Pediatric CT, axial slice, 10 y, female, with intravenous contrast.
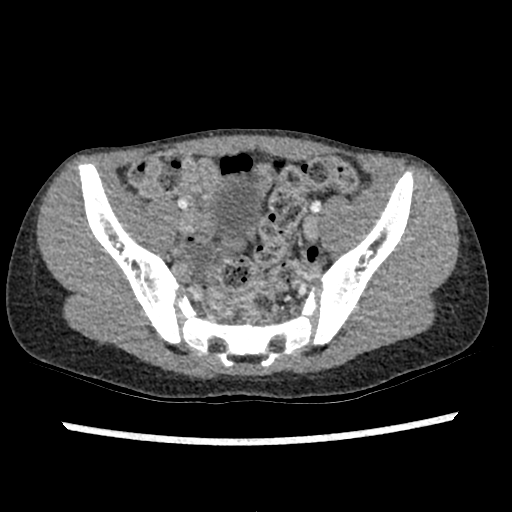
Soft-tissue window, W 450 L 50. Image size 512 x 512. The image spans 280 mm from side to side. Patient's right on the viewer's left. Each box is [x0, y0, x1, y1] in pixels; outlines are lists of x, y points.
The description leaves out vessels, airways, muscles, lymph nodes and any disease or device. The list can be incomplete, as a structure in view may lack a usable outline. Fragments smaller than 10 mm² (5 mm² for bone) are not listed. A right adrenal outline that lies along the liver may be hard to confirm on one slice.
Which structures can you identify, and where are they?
Small intestine: outline 244,150 288,159 276,174 265,200 260,189 246,177 222,183 206,196 205,207 212,215 219,234 227,240 244,238 249,248 247,251 228,251 214,255 205,269 203,283 197,283 173,251 198,222 190,202 179,198 177,194 194,177 199,157. The large intestine is at outline 171,148 181,148 193,156 194,171 192,177 184,186 173,193 151,199 143,197 128,180 130,167 147,154; outline 325,155 337,155 349,162 358,175 359,185 348,193 325,188 307,197 306,210 295,231 293,243 298,248 309,243 318,244 321,249 318,262 292,290 278,296 277,313 272,321 215,316 205,299 210,263 227,254 249,254 258,225 268,211 274,184 283,169 289,163. The urinary bladder is at outline 241,180 249,181 259,192 262,200 262,214 250,240 244,236 232,238 224,236 220,232 215,215 207,206 209,196 216,189. Bones at outline 81,164 92,164 96,169 108,203 123,230 139,246 158,256 175,278 178,287 173,307 180,336 178,342 170,342 159,334 136,298 123,270 93,234 85,211 78,167; outline 313,288 316,306 313,312 306,316 311,325 309,340 290,353 285,353 286,337 283,333 270,338 265,352 243,354 229,352 227,342 215,335 207,339 207,348 204,353 192,347 183,337 182,328 187,318 182,313 178,301 184,296 195,312 196,318 218,325 249,324 263,327 282,324 301,316; [218, 353, 232, 366]; [261, 353, 278, 366]; outline 406,172 411,173 413,186 408,218 400,240 373,272 356,306 330,340 315,344 313,340 319,319 322,276 373,229 395,185. Skin surface at outline 228,128 304,132 362,148 409,154 433,167 465,208 487,272 487,312 472,344 449,359 369,389 300,399 246,396 165,399 78,375 31,356 12,330 5,303 5,284 24,216 49,176 66,159 82,150 127,146.